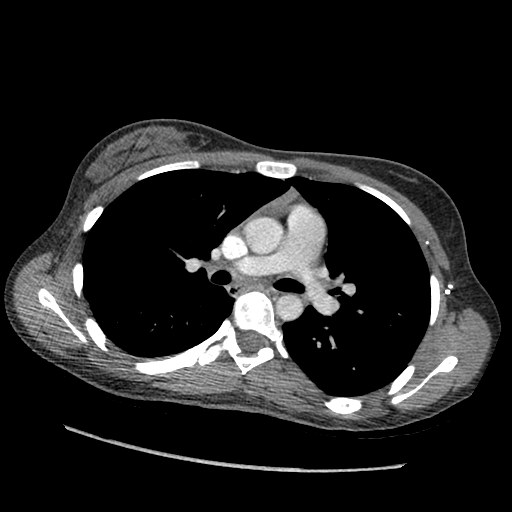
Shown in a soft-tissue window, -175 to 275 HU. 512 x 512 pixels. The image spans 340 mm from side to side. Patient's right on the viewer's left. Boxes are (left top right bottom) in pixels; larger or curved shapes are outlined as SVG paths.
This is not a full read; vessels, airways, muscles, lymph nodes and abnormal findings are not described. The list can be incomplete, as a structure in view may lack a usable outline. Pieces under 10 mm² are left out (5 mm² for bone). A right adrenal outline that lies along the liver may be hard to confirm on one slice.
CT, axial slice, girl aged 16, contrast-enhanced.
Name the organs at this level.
Spinal canal, right lung, left lung, thymus, esophagus, right breast and left breast.
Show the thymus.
Outline M291 186L299 194V196L295 200L285 204L273 205L262 208L264 205L285 194L291 188Z.
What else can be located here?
Spinal canal: outline M246 330H254L260 335L261 347L259 349L255 351H248L242 349L238 345V335Z
Right lung: outline M190 169L232 174L256 172L269 178L287 179L292 186L233 227L206 259L190 257L184 261L188 272L203 269L208 277L220 270L229 274L230 279L224 288L233 299V305L217 329L199 343L176 353L151 357L135 355L116 345L105 334L84 295L82 255L86 237L105 208L135 183L156 174Z
Left lung: outline M292 178L342 184L380 200L407 225L425 261L429 275L427 325L405 366L376 389L358 395H335L325 391L294 360L284 340L283 326L296 320L308 307L324 317L333 318L342 305L340 299L345 296L352 298L356 293V283L347 281L343 270L334 275L329 269L326 263L328 222L293 185Z with a hole M329 333L336 341V350L329 348Z with a hole M312 337H316L322 343L320 350L315 346Z
Esophagus: outline M238 281H251L258 283L260 285L257 288L248 289L242 291L237 295L232 296L227 292L226 286Z
Right breast: outline M154 119L200 124L228 135L232 142L226 149L173 152L142 160L112 174L82 199L69 192L78 166L100 141L120 128Z
Left breast: outline M353 156L397 162L433 180L447 194L458 212L463 227L465 253L461 257L448 253L424 212L397 189L351 167L348 160Z
Skeleton: outline M42 288L52 295L68 321L85 338L86 340L84 342L72 331L71 328L57 313L51 308L42 305L38 297V292Z; outline M77 264L81 265L82 268V284L79 295L76 293L73 285V269Z; outline M98 207L102 208L101 213L93 224L88 229L84 230L83 226L87 215L92 210Z; outline M88 319L93 320L104 335V346L106 348L104 350L96 344L89 334L85 325Z; outline M226 320L229 321L233 328L236 343L240 349L236 354L237 356L255 357L265 347L272 350L273 356L249 369L244 374L226 349H222L209 363L200 365L196 361L192 366H184L162 374H148L136 368L138 363L168 359L197 346L211 337Z with a hole M224 335L227 337L221 346L215 345L208 349L206 348L213 341Z; outline M180 162H197L198 164L197 166H189L161 171L139 179V177L145 172L167 164H174Z; outline M254 291L265 295L271 303L274 325L280 333L281 345L287 354L286 357L279 352L274 340L254 329H243L236 323L235 305L237 299L241 295Z; outline M264 161L291 164L295 167V170L293 174L288 177H274L266 175L258 171L257 167L259 162Z; outline M334 398H348L358 400L360 407L357 410L348 414L337 413L331 410L325 404Z; outline M361 186H367L377 190L394 201L405 212L409 219V223L405 221L387 203L365 189H363Z; outline M411 365L414 368L411 377L395 393H389L393 382L407 367Z; outline M451 355L457 359L456 364L451 370L448 372H438L434 374L411 395L400 402H392V399L395 396L407 393L418 386L445 358Z; outline M432 276L438 282L440 294L438 313L433 323L430 322L432 301L430 279Z
Outer skin contour: outline M158 118L203 124L251 144L275 150L327 152L390 160L409 166L438 184L457 209L469 262L499 318L495 344L470 393L441 413L398 429L367 433L329 431L247 411L118 397L81 381L35 353L13 328L4 304L2 292L13 265L55 219L78 166L90 150L119 128Z